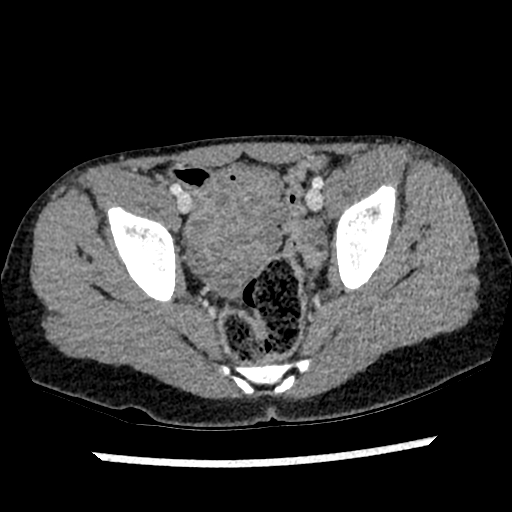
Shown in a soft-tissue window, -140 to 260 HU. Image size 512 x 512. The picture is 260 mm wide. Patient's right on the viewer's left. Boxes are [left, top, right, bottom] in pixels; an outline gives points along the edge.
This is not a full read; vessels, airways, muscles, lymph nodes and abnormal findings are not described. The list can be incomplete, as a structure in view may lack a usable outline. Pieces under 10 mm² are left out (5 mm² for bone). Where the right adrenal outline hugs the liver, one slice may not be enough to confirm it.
CT, axial slice, 10 y, girl, contrast-enhanced.
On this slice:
The small intestine is at outline 241,162 252,162 276,171 281,182 280,197 286,218 278,228 282,239 274,252 268,255 267,246 259,240 248,244 250,257 261,261 237,294 225,298 212,293 188,264 184,225 194,198 172,179 169,169 203,167 213,170. Rectum at outline 274,254 288,256 299,275 303,298 299,343 290,356 278,361 236,364 228,358 222,344 220,314 238,296 255,270. Uterus and cervix: [250, 242, 266, 258]. The large intestine is at outline 319,153 329,154 328,166 324,172 311,168 307,171 308,184 302,200 313,215 325,218 329,250 318,275 304,281 294,258 283,251 287,239 281,227 288,218 283,199 283,180 296,163. The bones are at outline 112,207 120,207 135,216 157,222 170,235 174,248 175,284 168,300 162,301 149,296 129,274 111,232 108,210; [224, 368, 228, 373]; [234, 377, 253, 393]; outline 303,360 308,361 307,369 301,371 298,367 289,367 280,377 273,382 253,381 237,370 237,368 239,367 262,367 266,365 279,366 284,365 286,362 300,362; [275, 376, 294, 392]; outline 383,185 394,189 395,198 386,251 367,281 351,289 344,285 339,275 335,246 338,223 348,208. The skin surface is at outline 275,134 398,136 430,148 461,170 510,244 510,300 488,357 475,368 429,393 381,411 325,423 269,422 234,430 167,427 138,412 95,405 37,382 22,358 1,299 1,261 33,202 65,172 99,156 210,138.